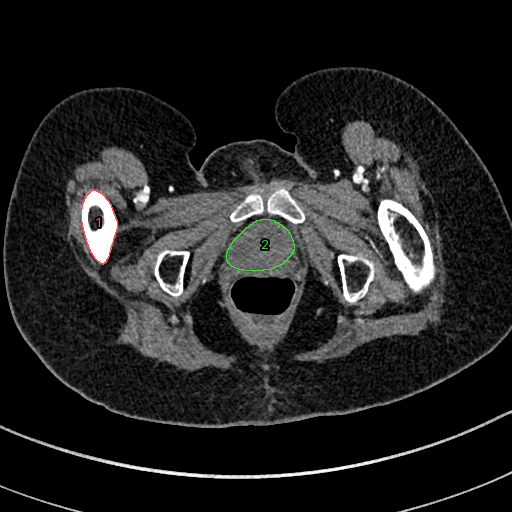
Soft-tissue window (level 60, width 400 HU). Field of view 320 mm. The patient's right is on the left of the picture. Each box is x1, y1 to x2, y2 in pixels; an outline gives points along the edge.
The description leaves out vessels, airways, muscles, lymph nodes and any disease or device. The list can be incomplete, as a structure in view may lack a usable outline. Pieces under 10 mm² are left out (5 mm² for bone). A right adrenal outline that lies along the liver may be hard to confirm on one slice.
Transverse CT slice, girl aged 9, contrast given.
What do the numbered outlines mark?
1: right proximal femur
2: urinary bladder
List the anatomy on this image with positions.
Urinary bladder: outline [260, 219, 274, 220, 288, 230, 294, 244, 292, 254, 282, 264, 270, 269, 244, 270, 231, 266, 226, 260, 226, 252, 230, 244, 246, 227]
Rectum: outline [241, 275, 287, 275, 293, 278, 297, 287, 296, 298, 287, 317, 280, 325, 270, 330, 259, 330, 247, 325, 239, 317, 230, 302, 228, 288, 232, 280]
Right proximal femur: outline [91, 190, 96, 190, 105, 196, 111, 204, 117, 220, 117, 229, 109, 256, 103, 264, 97, 261, 90, 252, 81, 222, 82, 203]
Left proximal femur: outline [384, 199, 394, 200, 406, 207, 420, 223, 428, 238, 436, 274, 430, 286, 421, 293, 415, 293, 408, 287, 402, 272, 394, 262, 378, 224, 378, 206]
Other bones: outline [167, 250, 189, 253, 183, 270, 181, 282, 182, 291, 177, 296, 174, 296, 164, 290, 154, 273, 158, 256]; outline [250, 195, 257, 195, 260, 197, 261, 204, 263, 207, 262, 211, 258, 213, 253, 213, 244, 219, 232, 221, 230, 216, 233, 212, 233, 206]; outline [277, 189, 287, 190, 289, 195, 298, 204, 301, 208, 301, 212, 304, 217, 302, 221, 294, 223, 281, 214, 272, 213, 268, 210, 268, 200, 270, 198, 270, 195, 274, 190]; outline [340, 255, 356, 256, 361, 259, 364, 258, 372, 264, 373, 277, 368, 284, 365, 294, 355, 301, 349, 301, 344, 297, 342, 275, 338, 264, 338, 256]
Skin surface: outline [340, 66, 381, 70, 414, 86, 448, 117, 487, 168, 511, 218, 510, 334, 471, 366, 417, 395, 358, 413, 316, 417, 283, 425, 204, 429, 140, 421, 92, 403, 56, 377, 18, 330, 1, 279, 1, 232, 10, 196, 26, 148, 48, 112, 66, 97, 88, 88, 120, 86, 141, 90, 171, 105, 188, 120, 195, 136, 193, 156, 199, 161, 233, 142, 268, 140, 287, 144, 289, 138, 275, 115, 281, 93, 306, 74]